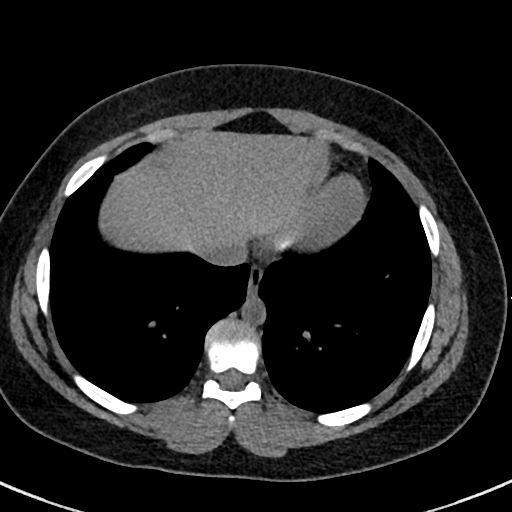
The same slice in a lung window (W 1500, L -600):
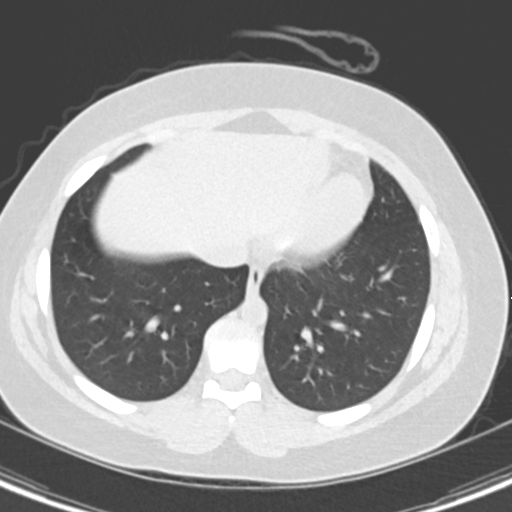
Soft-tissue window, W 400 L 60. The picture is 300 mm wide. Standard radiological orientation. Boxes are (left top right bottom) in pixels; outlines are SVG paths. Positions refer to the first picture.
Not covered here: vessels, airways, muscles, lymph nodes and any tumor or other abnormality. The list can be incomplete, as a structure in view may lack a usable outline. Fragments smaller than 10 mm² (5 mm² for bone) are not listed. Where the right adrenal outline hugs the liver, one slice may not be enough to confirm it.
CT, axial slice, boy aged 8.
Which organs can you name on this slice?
Right lung, liver, vertebral canal, esophagus, left lung and heart.
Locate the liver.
Outline M200 131L319 140L327 146L329 166L293 218L274 231L223 239L200 250H133L107 241L100 231L99 213L115 178L173 140Z.
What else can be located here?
Right lung: outline M144 143L151 148L111 176L97 204L95 229L103 245L109 250L136 256L190 254L224 268L245 264L249 268V276L243 302L211 324L205 332L203 350L189 380L164 399L129 401L93 383L64 352L52 316L50 247L66 201L99 168L129 148Z with a hole M151 319L158 323L149 330L146 325Z
Vertebral canal: (218 369 248 390)
Esophagus: (249 266 262 290)
Left lung: outline M370 160L380 164L399 183L419 217L429 249V294L415 338L399 372L379 392L366 401L336 411H311L289 401L270 378L262 352L268 308L258 289L271 264L284 260L299 266L303 258L325 254L358 225L372 199Z with a hole M305 329L312 334L310 344L301 336Z
Heart: outline M339 172H350L355 175L365 195V206L361 216L345 233L316 249L281 248L266 241L269 236L291 226L314 193Z
Bone: (36 250 49 311); outline M102 156L104 159L101 164L75 190L67 195L65 191L71 177L85 163Z; outline M76 377H80L120 401L134 406L135 409L129 413H118L108 409L86 394L77 384L75 379Z; outline M208 380H213L221 390L234 392L242 391L250 382H254L258 385L260 390V397L256 400H248L242 402L236 407L231 408L217 398L203 396L204 385Z; (206 320 259 373); outline M366 404L369 407V409L365 414L343 425L330 426L320 422L318 419L320 416L325 414H330Z; outline M429 306L433 307L434 312L431 333L420 357L408 369L412 356L414 342L420 329L424 315Z; outline M421 207H424L429 212L438 230L439 246L436 254L432 251L430 247L424 226L420 218Z
Body surface (skin): outline M211 64L284 65L364 84L415 112L439 136L455 160L497 244L510 290V312L497 362L480 403L463 426L436 447L385 467L317 481L280 482L182 475L115 465L66 447L30 428L1 401V208L47 147L89 107L150 78Z